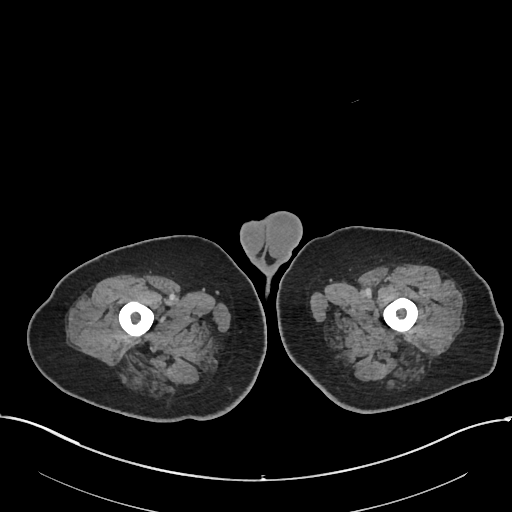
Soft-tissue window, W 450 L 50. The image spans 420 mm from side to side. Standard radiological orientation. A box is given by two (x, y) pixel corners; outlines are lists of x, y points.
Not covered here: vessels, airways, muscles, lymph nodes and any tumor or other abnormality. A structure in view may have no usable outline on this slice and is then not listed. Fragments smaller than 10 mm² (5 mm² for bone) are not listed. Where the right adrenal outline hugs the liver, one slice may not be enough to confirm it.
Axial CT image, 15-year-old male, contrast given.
On this slice:
[{"structure": "gonads (testes)", "location": ["(241, 221)-(264, 254)", "(269, 212)-(301, 258)"]},
{"structure": "bones", "location": ["(118, 301)-(153, 336)", "(383, 298)-(417, 331)"]},
{"structure": "skin surface", "location": ["outline (179, 234) (197, 236) (217, 244) (247, 275) (263, 299) (267, 315) (267, 345) (259, 372) (247, 394) (222, 415) (162, 423) (93, 405) (65, 393) (47, 379) (32, 359) (26, 336) (34, 313) (56, 285) (69, 272) (105, 252)", "outline (275, 212) (288, 212) (295, 216) (307, 240) (350, 226) (368, 226) (413, 232) (456, 250) (486, 282) (503, 325) (497, 360) (491, 371) (480, 379) (388, 411) (359, 413) (335, 403) (290, 358) (280, 338) (274, 314) (276, 280) (250, 261) (240, 240) (245, 224)"]}]